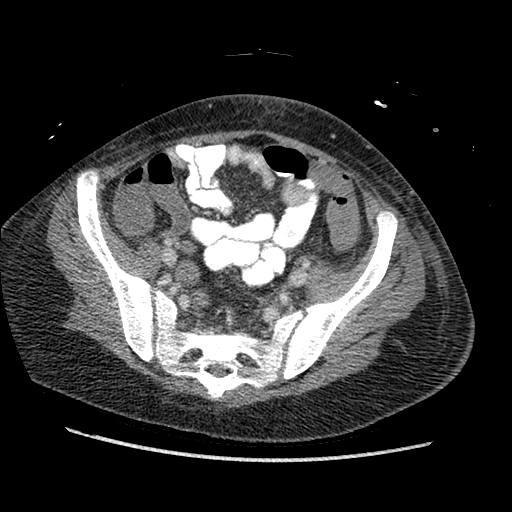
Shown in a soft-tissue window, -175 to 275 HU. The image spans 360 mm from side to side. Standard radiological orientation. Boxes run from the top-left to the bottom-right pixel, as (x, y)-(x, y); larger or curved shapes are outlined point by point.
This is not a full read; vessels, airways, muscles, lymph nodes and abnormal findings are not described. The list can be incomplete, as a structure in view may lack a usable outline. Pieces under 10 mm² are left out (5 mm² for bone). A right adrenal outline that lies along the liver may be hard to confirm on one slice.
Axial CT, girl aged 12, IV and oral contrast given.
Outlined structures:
| Structure | Location |
|---|---|
| Small intestine | outline (232, 142) (256, 147) (286, 145) (298, 149) (309, 161) (311, 178) (320, 194) (321, 200) (313, 211) (307, 236) (288, 254) (281, 273) (260, 285) (247, 283) (234, 264) (218, 271) (210, 269) (203, 258) (206, 246) (195, 238) (190, 224) (193, 218) (201, 217) (239, 226) (260, 212) (270, 213) (279, 222) (285, 211) (280, 196) (267, 188) (247, 165) (224, 163) (217, 169) (216, 176) (232, 201) (234, 212) (225, 215) (201, 207) (190, 200) (184, 176) (166, 151) (166, 147) (174, 143) (209, 146); 61.8 cm² |
| Large intestine | outline (158, 151) (164, 152) (169, 158) (173, 178) (187, 209) (187, 230) (196, 244) (192, 255) (206, 282) (206, 290) (200, 296) (191, 295) (188, 286) (176, 276) (178, 251) (168, 232) (170, 220) (162, 210) (155, 212) (155, 229) (137, 238) (122, 233) (113, 218) (114, 196) (121, 179) (140, 161); outline (315, 159) (344, 169) (348, 172) (353, 183) (358, 210) (358, 235) (352, 249) (346, 253) (338, 252) (331, 241) (327, 215) (330, 197) (314, 178) (312, 162); 42.1 cm² |
| Bones | outline (87, 172) (93, 172) (97, 177) (95, 195) (98, 219) (111, 255) (121, 269) (141, 278) (150, 287) (153, 355) (149, 360) (139, 356) (126, 341) (117, 298) (107, 272) (81, 232) (77, 183) (78, 178); outline (385, 212) (393, 215) (397, 227) (383, 277) (344, 316) (320, 354) (303, 371) (290, 378) (285, 378) (283, 373) (289, 343) (300, 319) (280, 345) (281, 361) (274, 373) (276, 377) (258, 387) (244, 382) (213, 397) (196, 377) (167, 371) (169, 369) (156, 355) (158, 332) (162, 329) (158, 326) (154, 298) (158, 290) (175, 305) (173, 327) (168, 331) (177, 337) (182, 333) (199, 336) (211, 332) (214, 335) (239, 334) (255, 339) (259, 345) (271, 346) (277, 341) (273, 340) (274, 327) (279, 319) (298, 311) (303, 319) (308, 314) (308, 307) (335, 301) (359, 279) (376, 247) (377, 218) with a hole (191, 347) (199, 347) (203, 356) (193, 364) (179, 366) (177, 359) with a hole (242, 350) (258, 357) (264, 368) (256, 373) (238, 362) (236, 356) with a hole (213, 365) (230, 365) (236, 374) (231, 379) (212, 379) (207, 371) |
| Skin surface | outline (230, 94) (290, 98) (333, 114) (371, 143) (421, 199) (455, 261) (474, 322) (473, 344) (467, 360) (437, 393) (375, 425) (347, 435) (300, 443) (256, 444) (143, 425) (50, 391) (32, 378) (16, 344) (1, 294) (2, 225) (71, 166) (120, 134) (184, 104) |